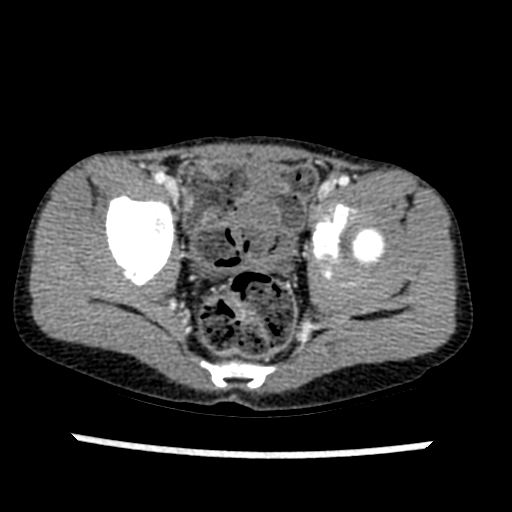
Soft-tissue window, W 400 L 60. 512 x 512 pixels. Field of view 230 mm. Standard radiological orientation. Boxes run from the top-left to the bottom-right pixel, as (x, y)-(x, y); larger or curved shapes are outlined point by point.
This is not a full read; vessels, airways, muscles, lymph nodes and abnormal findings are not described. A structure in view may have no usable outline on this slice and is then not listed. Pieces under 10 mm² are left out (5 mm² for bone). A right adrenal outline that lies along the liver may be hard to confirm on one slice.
Axial CT, boy, 6 years old, with intravenous and oral contrast.
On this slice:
[{"structure": "small intestine", "location": ["outline (226, 158) (242, 158) (253, 164) (256, 184) (251, 197) (237, 213) (203, 223) (191, 231) (185, 230) (183, 196) (177, 178) (178, 165) (189, 159)"]},
{"structure": "large intestine", "location": ["outline (298, 164) (314, 167) (319, 179) (307, 201) (308, 215) (297, 234) (295, 252) (289, 262) (279, 270) (247, 263) (229, 273) (204, 272) (192, 254) (192, 234) (198, 228) (213, 223) (235, 224) (250, 234) (275, 228) (279, 223) (276, 203) (285, 187) (280, 173)"]},
{"structure": "rectum", "location": ["outline (242, 268) (260, 270) (277, 278) (289, 288) (295, 301) (293, 335) (284, 348) (270, 356) (219, 356) (204, 345) (198, 333) (196, 316) (203, 298) (221, 288)"]},
{"structure": "left femoral head", "location": ["outline (366, 228) (372, 228) (380, 232) (384, 240) (383, 252) (379, 259) (373, 263) (363, 263) (357, 261) (353, 253) (353, 243) (356, 236) (358, 233)"]},
{"structure": "other bones", "location": ["outline (121, 196) (134, 201) (159, 201) (169, 208) (172, 217) (173, 239) (167, 260) (153, 277) (141, 285) (125, 276) (125, 270) (116, 262) (107, 240) (106, 216) (109, 205) (113, 199)", "outline (202, 361) (211, 365) (218, 366) (226, 365) (233, 362) (236, 364) (273, 367) (274, 369) (268, 373) (265, 376) (263, 382) (255, 388) (248, 386) (248, 384) (253, 379) (252, 377) (236, 375) (223, 377) (222, 379) (226, 384) (223, 387) (220, 387) (212, 381) (211, 373) (207, 368) (201, 365) (200, 363)", "outline (338, 204) (349, 208) (349, 211) (345, 225) (338, 236) (338, 254) (335, 259) (336, 260) (334, 260) (329, 254) (325, 254) (322, 258) (319, 259) (315, 256) (313, 251) (313, 235) (316, 230) (316, 225) (319, 222) (324, 222) (324, 219) (326, 217) (328, 217) (331, 222) (333, 220) (333, 213) (335, 207)", "(358, 263)-(370, 268)"]},
{"structure": "outer skin contour", "location": ["outline (210, 136) (276, 136) (304, 140) (394, 164) (431, 185) (451, 208) (463, 245) (472, 322) (462, 346) (446, 361) (403, 385) (338, 403) (285, 411) (257, 411) (233, 405) (200, 406) (156, 399) (93, 379) (33, 351) (16, 328) (14, 285) (28, 227) (52, 183) (72, 165) (97, 153)"]}]